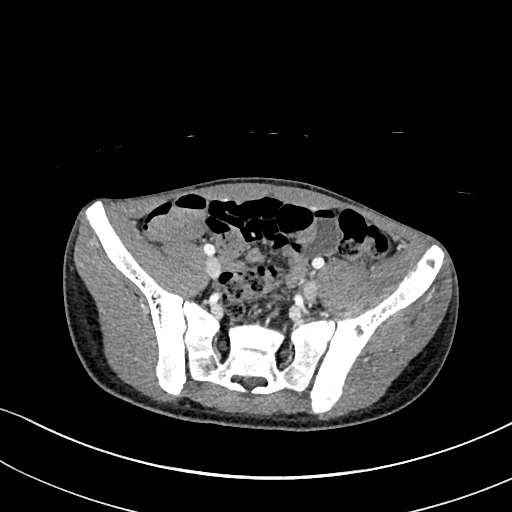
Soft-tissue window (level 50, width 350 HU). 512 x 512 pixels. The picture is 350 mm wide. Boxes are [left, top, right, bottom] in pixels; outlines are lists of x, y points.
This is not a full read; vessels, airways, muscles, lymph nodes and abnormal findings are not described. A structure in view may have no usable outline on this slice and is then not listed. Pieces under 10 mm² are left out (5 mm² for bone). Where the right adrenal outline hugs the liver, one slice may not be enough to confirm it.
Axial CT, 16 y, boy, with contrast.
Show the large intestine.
At [217, 264, 284, 319]; [336, 208, 391, 265].
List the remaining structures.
Small intestine: outline 191,192 209,199 226,200 272,196 313,210 332,209 338,230 337,244 330,255 311,258 304,279 289,288 285,285 285,271 277,263 263,262 223,269 215,245 206,237 151,241 142,234 140,225 145,214 170,198
Skeleton: outline 98,202 126,250 162,289 179,296 182,307 186,301 194,303 217,320 218,328 211,338 211,348 221,365 230,357 230,330 257,325 283,337 273,354 275,368 280,372 295,360 296,350 291,336 298,327 323,320 332,321 336,328 339,321 355,318 375,308 416,270 425,253 434,245 443,253 442,263 421,295 390,314 374,329 350,366 339,397 326,411 313,410 311,392 329,349 329,340 301,390 285,386 266,394 252,391 267,386 267,379 260,375 232,375 230,381 239,384 243,391 195,379 190,368 188,346 184,342 185,380 180,391 172,394 159,384 156,373 159,352 147,298 108,257 87,217 86,211
Outer skin contour: outline 248,177 294,180 324,188 423,232 445,248 457,279 455,330 440,370 413,401 383,417 336,429 288,431 230,427 177,419 144,409 108,393 87,373 68,330 62,285 66,245 80,211 88,203 102,198 161,194 187,190 213,180